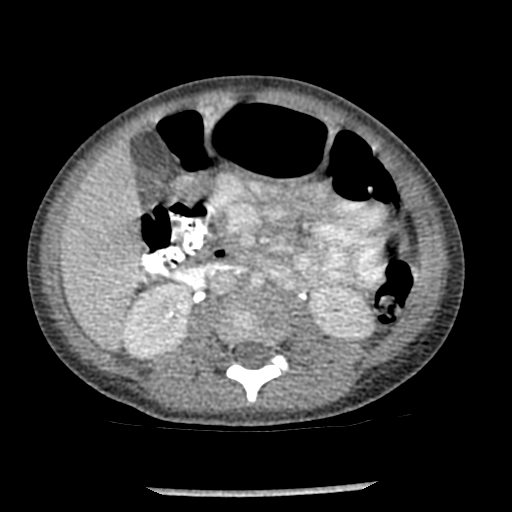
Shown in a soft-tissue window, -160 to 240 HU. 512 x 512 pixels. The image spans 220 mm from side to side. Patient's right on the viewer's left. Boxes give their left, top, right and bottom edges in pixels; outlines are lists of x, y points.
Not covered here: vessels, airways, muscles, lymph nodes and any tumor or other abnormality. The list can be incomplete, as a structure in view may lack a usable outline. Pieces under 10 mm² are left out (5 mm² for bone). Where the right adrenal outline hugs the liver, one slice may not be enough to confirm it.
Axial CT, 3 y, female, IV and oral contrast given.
Outlined structures:
Liver at outline (125, 138) (135, 194) (136, 288) (123, 315) (119, 347) (112, 352) (86, 333) (72, 311) (62, 280) (61, 248) (68, 211) (78, 188) (101, 156). The right kidney is at outline (169, 282) (187, 284) (194, 291) (193, 306) (183, 339) (173, 351) (152, 358) (138, 357) (129, 352) (124, 345) (126, 314) (139, 294). Gallbladder at outline (144, 129) (152, 129) (160, 138) (167, 151) (169, 158) (168, 172) (166, 176) (161, 179) (145, 175) (140, 172) (132, 163) (129, 140) (134, 134). The large intestine is at outline (184, 107) (196, 107) (203, 113) (207, 147) (221, 163) (215, 170) (208, 195) (211, 223) (200, 248) (166, 273) (152, 276) (142, 265) (138, 216) (156, 200) (171, 194) (172, 181) (178, 170) (154, 124) (161, 116); outline (337, 127) (349, 128) (363, 137) (392, 173) (405, 205) (405, 217) (402, 221) (396, 220) (392, 210) (374, 200) (355, 203) (340, 199) (329, 191) (323, 179) (323, 170); outline (387, 241) (392, 242) (417, 269) (418, 282) (406, 312) (398, 323) (388, 333) (384, 334) (378, 325) (377, 312) (372, 302) (372, 295) (384, 275) (384, 244). Duodenum at outline (224, 245) (250, 253) (263, 254) (273, 262) (287, 266) (295, 275) (295, 287) (291, 290) (279, 287) (269, 282) (266, 275) (260, 270) (253, 270) (241, 277) (224, 273) (217, 274) (201, 290) (195, 289) (188, 282) (171, 277) (174, 270) (202, 249) (213, 249). Stomach: outline (240, 98) (273, 101) (328, 120) (331, 134) (320, 170) (298, 181) (275, 182) (248, 175) (222, 161) (208, 143) (209, 126) (225, 104). The small intestine is at outline (220, 168) (283, 186) (319, 179) (327, 193) (338, 201) (356, 206) (373, 202) (388, 211) (402, 231) (399, 238) (389, 236) (383, 241) (382, 271) (370, 294) (368, 296) (350, 285) (329, 283) (298, 293) (299, 274) (291, 264) (258, 249) (227, 242) (209, 243) (213, 227) (211, 195). Left kidney: outline (320, 287) (349, 288) (365, 297) (376, 318) (372, 334) (362, 340) (347, 340) (336, 338) (323, 331) (317, 325) (310, 307) (310, 294) (314, 289). Bones: outline (276, 356) (281, 356) (284, 359) (287, 365) (286, 369) (281, 369) (279, 375) (264, 382) (257, 390) (255, 399) (253, 401) (250, 401) (248, 399) (247, 392) (243, 385) (237, 380) (228, 377) (226, 374) (228, 368) (234, 364) (237, 364) (246, 369) (258, 370) (266, 365) (272, 364) (272, 360). Skin surface: outline (233, 75) (294, 79) (328, 90) (353, 103) (389, 129) (419, 158) (439, 185) (455, 217) (463, 247) (464, 282) (457, 315) (449, 333) (436, 353) (414, 375) (379, 399) (354, 411) (328, 419) (263, 427) (193, 425) (156, 419) (102, 394) (78, 377) (49, 345) (36, 318) (27, 279) (30, 231) (46, 191) (69, 157) (99, 127) (130, 106) (181, 84).